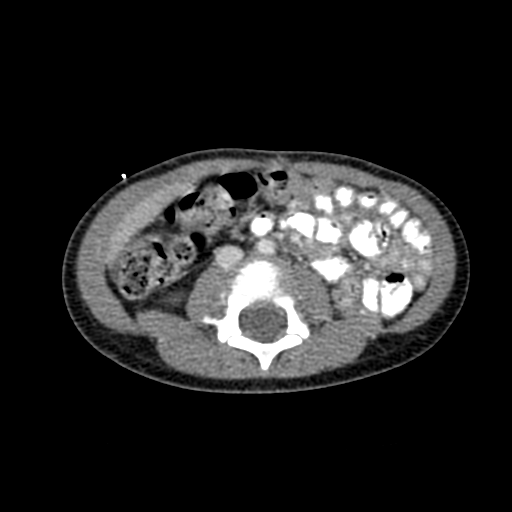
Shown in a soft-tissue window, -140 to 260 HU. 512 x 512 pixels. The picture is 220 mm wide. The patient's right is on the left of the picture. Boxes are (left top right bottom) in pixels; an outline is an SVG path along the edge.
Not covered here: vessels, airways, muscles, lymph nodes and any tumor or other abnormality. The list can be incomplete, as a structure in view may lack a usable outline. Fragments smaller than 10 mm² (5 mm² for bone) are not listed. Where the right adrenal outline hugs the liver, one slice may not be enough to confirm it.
CT, axial slice, female, 4 years old, with intravenous and oral contrast.
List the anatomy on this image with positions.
- Liver: outline M179 182H190L192 184L185 191L171 199L125 245L113 265L109 268L107 263L108 245L112 232L120 218L142 199L169 184Z
- Large intestine: outline M260 166L285 167L303 174L330 178L336 183L326 192L299 193L280 205H266L248 213L227 227L192 264L151 295L136 302L120 296L114 271L126 248L174 200L207 176Z; (331 276 361 310)
- Small intestine: outline M342 185L353 186L365 193L386 195L407 208L429 234L433 249L429 280L422 290L412 294L406 307L391 317L368 319L358 312L364 293V280L359 274L350 273L331 282L292 245L272 237L256 236L247 229L249 219L257 212L282 207L297 196L324 194Z
- Skeleton: outline M255 259H266L286 270V292L309 333L299 344L280 350L266 369H262L259 359L250 351L231 346L226 341L221 342L218 339V327L214 323L204 321L205 317L216 320L224 318L232 289L231 282L236 277L237 270L244 263Z with a hole M266 298L286 310L288 327L285 336L276 342L263 344L241 334L238 314L243 307Z
- Outer skin contour: outline M216 148L344 154L394 170L430 190L457 221L469 258L465 298L444 334L425 352L393 369L330 387L283 393H217L176 387L130 371L99 352L74 324L63 294V260L76 225L104 192L127 176L175 156Z